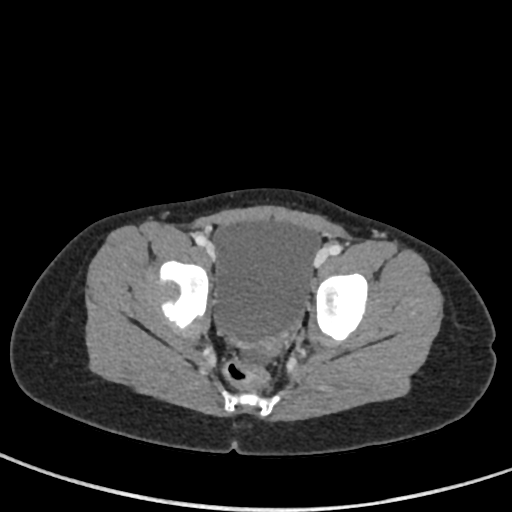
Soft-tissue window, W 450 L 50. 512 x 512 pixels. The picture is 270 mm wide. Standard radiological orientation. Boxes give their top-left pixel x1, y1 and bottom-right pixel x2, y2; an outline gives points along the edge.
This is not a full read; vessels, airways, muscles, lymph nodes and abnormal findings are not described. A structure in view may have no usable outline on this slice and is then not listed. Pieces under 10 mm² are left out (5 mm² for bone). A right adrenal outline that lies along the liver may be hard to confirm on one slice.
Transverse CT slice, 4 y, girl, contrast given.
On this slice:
Bladder at outline [262, 220, 311, 230, 318, 235, 319, 244, 313, 257, 306, 298, 295, 320, 275, 335, 246, 341, 223, 331, 216, 323, 218, 272, 214, 237, 220, 228, 228, 224]. Rectum: outline [230, 360, 236, 360, 261, 366, 266, 370, 269, 375, 270, 380, 268, 385, 264, 389, 259, 391, 242, 391, 233, 387, 226, 381, 222, 374, 223, 366, 226, 362]. The uterus with cervix is at x1=261 y1=336 x2=283 y2=354. The bone is at outline [169, 261, 199, 266, 204, 270, 207, 277, 208, 290, 205, 310, 200, 316, 196, 316, 183, 328, 178, 326, 174, 321, 171, 321, 162, 309, 163, 304, 167, 302, 174, 303, 181, 294, 180, 286, 175, 281, 162, 280, 160, 277, 161, 267]; outline [223, 392, 227, 393, 232, 397, 237, 398, 243, 395, 252, 394, 268, 402, 275, 396, 279, 398, 272, 406, 271, 410, 267, 414, 262, 415, 262, 408, 257, 402, 251, 405, 248, 403, 241, 403, 238, 401, 233, 405, 233, 409, 231, 411, 226, 409, 226, 399]; outline [355, 273, 361, 275, 367, 284, 364, 312, 356, 327, 344, 339, 336, 340, 323, 332, 318, 324, 317, 291, 322, 282, 332, 276]. Body surface (skin) at outline [250, 188, 291, 189, 321, 197, 410, 234, 440, 251, 463, 272, 489, 312, 494, 328, 495, 351, 489, 385, 467, 414, 435, 433, 393, 445, 317, 457, 253, 458, 188, 453, 108, 435, 44, 409, 22, 390, 10, 363, 14, 324, 37, 279, 76, 235, 91, 224, 121, 212].